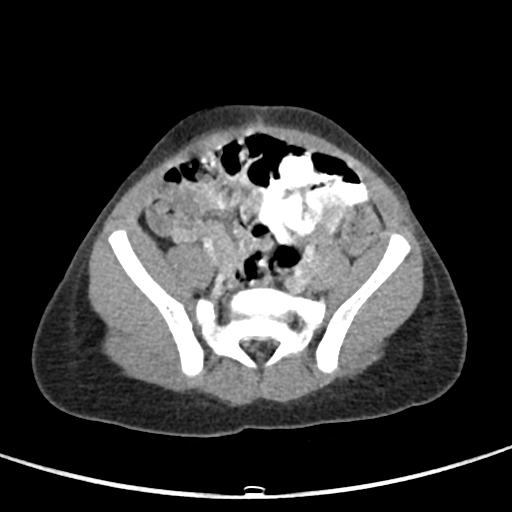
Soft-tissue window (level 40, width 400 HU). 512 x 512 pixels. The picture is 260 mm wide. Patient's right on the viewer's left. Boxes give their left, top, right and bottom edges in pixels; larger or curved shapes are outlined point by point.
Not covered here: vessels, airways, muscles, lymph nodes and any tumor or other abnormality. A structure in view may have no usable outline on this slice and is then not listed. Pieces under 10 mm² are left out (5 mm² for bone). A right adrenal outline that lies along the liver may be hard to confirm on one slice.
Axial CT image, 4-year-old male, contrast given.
Outlined structures:
The small intestine is at outline (255, 131) (269, 132) (343, 158) (363, 179) (368, 197) (345, 211) (335, 240) (319, 249) (311, 242) (300, 245) (278, 241) (264, 261) (266, 275) (274, 284) (272, 287) (258, 286) (230, 293) (210, 237) (179, 242) (172, 239) (177, 231) (188, 229) (192, 224) (188, 194) (179, 185) (157, 180) (172, 164). Large intestine at outline (159, 185) (172, 185) (184, 190) (186, 194) (186, 206) (190, 216) (190, 225) (188, 227) (182, 227) (168, 237) (163, 237) (157, 234) (149, 226) (145, 218) (148, 198) (152, 191); outline (280, 242) (285, 244) (296, 245) (302, 250) (303, 258) (296, 268) (278, 280) (273, 281) (268, 275) (266, 269) (266, 261) (271, 250); outline (364, 202) (368, 202) (373, 208) (380, 224) (380, 232) (367, 249) (357, 257) (348, 253) (341, 246) (339, 235) (342, 221) (348, 210). Bones: outline (118, 230) (123, 230) (126, 233) (133, 252) (149, 276) (169, 296) (182, 305) (191, 323) (193, 335) (203, 354) (201, 370) (195, 375) (188, 375) (182, 370) (180, 353) (167, 322) (157, 306) (136, 285) (117, 258) (108, 239) (112, 233); outline (254, 288) (270, 288) (293, 297) (322, 302) (325, 308) (321, 321) (312, 330) (306, 345) (271, 364) (267, 365) (280, 344) (277, 339) (257, 335) (241, 338) (238, 345) (254, 364) (247, 366) (214, 350) (202, 332) (196, 307) (200, 300) (210, 302) (215, 326) (224, 328) (232, 321) (250, 317) (234, 311) (231, 303) (239, 292) with a hole (289, 309) (295, 310) (308, 325) (300, 334) (271, 318) (280, 316); outline (393, 234) (402, 236) (408, 243) (409, 250) (396, 268) (372, 292) (354, 315) (339, 348) (336, 367) (330, 372) (321, 370) (317, 365) (316, 351) (330, 320) (339, 307) (375, 271). Skin surface: outline (224, 103) (294, 105) (319, 112) (354, 136) (398, 181) (445, 264) (465, 315) (465, 360) (457, 380) (444, 394) (428, 403) (375, 419) (293, 430) (251, 430) (210, 438) (155, 435) (91, 421) (58, 409) (44, 397) (32, 371) (32, 344) (44, 308) (80, 242) (117, 188) (174, 124) (201, 108).